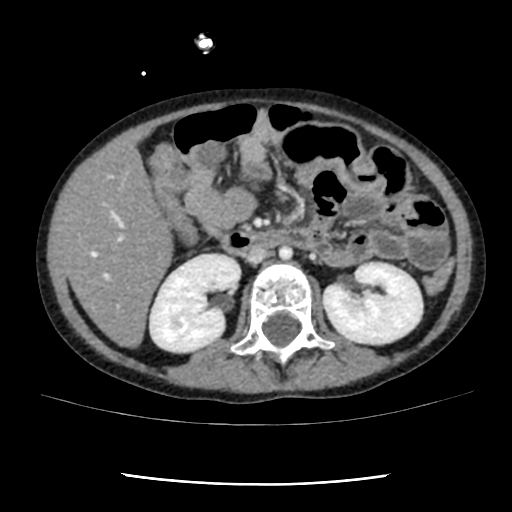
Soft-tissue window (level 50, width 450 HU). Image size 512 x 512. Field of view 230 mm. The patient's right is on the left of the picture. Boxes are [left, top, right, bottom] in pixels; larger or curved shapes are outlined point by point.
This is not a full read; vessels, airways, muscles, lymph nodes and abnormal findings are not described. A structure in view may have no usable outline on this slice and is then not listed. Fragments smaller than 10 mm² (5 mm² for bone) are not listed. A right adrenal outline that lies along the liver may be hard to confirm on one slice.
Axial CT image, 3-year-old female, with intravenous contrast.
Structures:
[{"structure": "spinal canal", "location": ["outline 277,314 287,314 291,316 297,324 297,333 294,338 288,343 282,345 276,344 271,341 267,337 265,332 266,322 270,317"]},
{"structure": "liver", "location": ["outline 152,128 150,134 138,142 137,152 169,230 172,253 149,302 141,341 137,347 128,348 97,325 75,293 65,269 65,234 69,207 82,181 106,157"]},
{"structure": "duodenum", "location": ["outline 286,229 301,229 324,238 331,246 329,256 322,259 313,251 302,249 291,244 283,244 274,247 259,246 243,253 231,254 221,243 223,236 230,231 257,233"]},
{"structure": "small intestine", "location": ["outline 234,103 251,103 258,108 273,103 289,104 309,110 314,118 298,121 286,128 279,137 279,149 267,146 272,169 268,182 239,179 240,140 236,138 225,144 230,154 214,175 211,186 220,192 234,185 241,186 254,196 257,206 247,220 216,239 204,231 184,204 192,171 172,143 170,132 172,124 183,116", "outline 324,160 340,162 351,179 370,187 383,202 412,193 422,193 435,200 445,212 449,225 451,248 447,256 428,271 408,259 377,257 346,267 327,265 325,261 332,252 345,248 351,233 366,227 367,222 365,219 339,216 332,228 322,235 304,226 307,201 298,189 296,169"]},
{"structure": "large intestine", "location": ["outline 158,142 170,143 190,171 187,187 178,196 178,199 199,234 199,243 191,247 182,246 175,238 164,216 148,171 146,158 154,152 155,144", "outline 301,122 346,124 359,134 361,146 365,150 368,151 374,144 394,148 405,158 411,169 411,188 402,195 387,200 379,197 371,185 353,178 339,159 325,158 292,165 283,155 280,141 286,131", "outline 450,257 453,257 455,260 455,266 451,276 440,293 434,296 428,296 423,289 421,276 425,275 431,277 434,271"]},
{"structure": "right kidney", "location": ["outline 205,253 229,256 241,270 241,276 234,285 206,293 209,305 224,314 225,329 216,340 197,351 175,353 164,350 149,334 149,315 154,298 172,271"]},
{"structure": "left kidney", "location": ["outline 367,261 387,262 408,272 417,282 423,299 423,312 417,326 404,337 385,345 364,345 347,340 330,322 322,302 325,288 333,282 341,283 357,296 363,290 385,296 388,293 379,285 363,285 354,278 353,272"]},
{"structure": "bones", "location": ["outline 275,264 291,265 301,272 310,290 310,321 313,330 321,339 333,342 332,347 302,346 284,361 278,351 259,349 254,353 239,354 231,349 248,334 250,329 252,291 258,276 263,270 with a hole 279,307 289,309 302,320 301,333 286,346 273,346 261,334 263,317"]},
{"structure": "skin surface", "location": ["outline 267,89 314,90 355,101 407,131 445,163 467,192 483,235 485,277 472,315 443,349 420,366 377,387 344,397 284,398 243,404 190,400 137,387 96,368 61,337 40,294 36,267 38,230 58,179 92,139 139,109 197,93"]}]